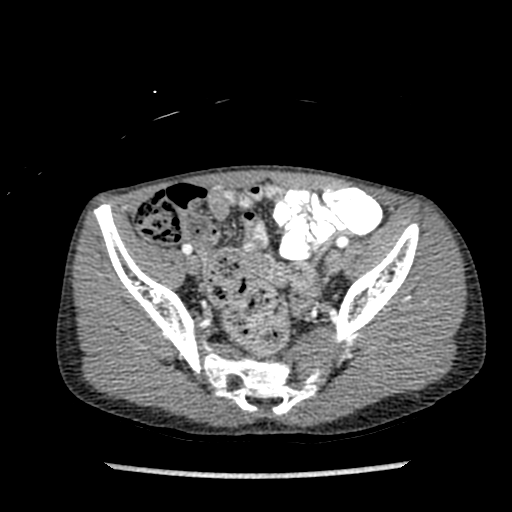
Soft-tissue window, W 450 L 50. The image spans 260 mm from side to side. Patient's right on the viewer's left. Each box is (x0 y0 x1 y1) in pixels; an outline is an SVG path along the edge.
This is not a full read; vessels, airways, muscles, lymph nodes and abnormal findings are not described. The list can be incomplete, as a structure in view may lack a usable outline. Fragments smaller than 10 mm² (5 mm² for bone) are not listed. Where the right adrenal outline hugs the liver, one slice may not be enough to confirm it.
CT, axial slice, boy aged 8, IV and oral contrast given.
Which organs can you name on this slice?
Small intestine and large intestine.
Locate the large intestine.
Outline M182 182L207 188L203 211L216 227L225 247L253 252L282 263H306L317 270L320 279L317 293L304 311L294 314L289 309V329L283 344L274 354L267 357L255 355L231 338L208 299L203 266L192 243L182 241L174 246L158 245L135 230L132 221L137 207L155 192Z.
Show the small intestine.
Outline M214 184L227 188L275 184L302 191L357 186L377 201L384 210V216L373 232L363 236L352 232L335 233L309 257L297 261L278 251L280 235L267 203L259 206V216L268 235L267 246L252 250L239 245L242 232L239 213L234 211L224 218L212 213L210 193Z.
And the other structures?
- Skeleton: outline M102 204L110 205L117 232L134 263L156 283L169 288L189 314L193 321L192 333L201 367L198 372L180 355L173 342L163 335L162 329L118 276L94 213V210Z; outline M211 353L234 362H242L247 359L258 363L284 365L289 371L283 385L297 391L303 390L307 385V379L318 372L316 380L310 382L315 386L314 393L296 402L286 412L277 414L273 408L283 402L284 399L280 395L263 397L256 395L255 389L249 388L251 393H246L244 399L256 409L245 410L233 398L216 395L218 389L209 379L204 367V359Z with a hole M227 373L240 375L246 386L232 393L226 392L223 389Z; outline M411 224H416L418 238L411 265L404 280L387 303L367 323L354 331L347 340L343 338L339 340L337 325L333 319L339 313L348 290L354 282L386 256Z
- Outer skin contour: outline M237 164L319 168L415 192L435 203L463 238L479 280L486 346L483 361L475 375L459 389L410 415L361 431L319 436L184 433L113 415L74 395L58 366L56 322L68 246L86 204L97 194L113 188Z